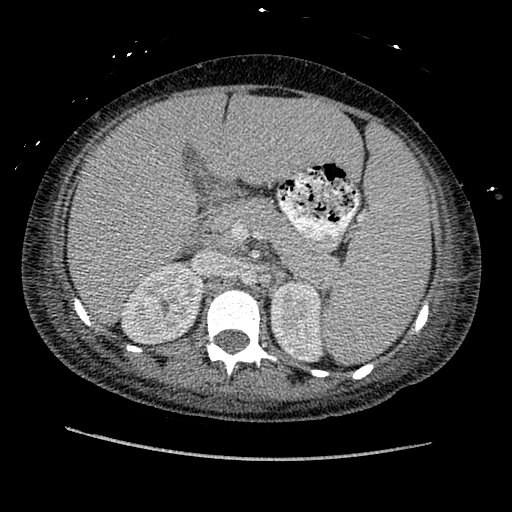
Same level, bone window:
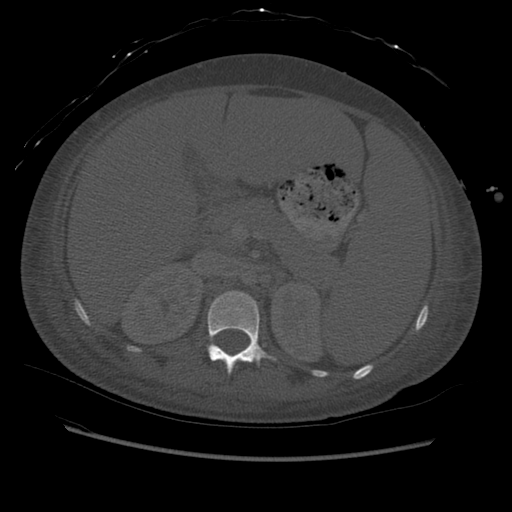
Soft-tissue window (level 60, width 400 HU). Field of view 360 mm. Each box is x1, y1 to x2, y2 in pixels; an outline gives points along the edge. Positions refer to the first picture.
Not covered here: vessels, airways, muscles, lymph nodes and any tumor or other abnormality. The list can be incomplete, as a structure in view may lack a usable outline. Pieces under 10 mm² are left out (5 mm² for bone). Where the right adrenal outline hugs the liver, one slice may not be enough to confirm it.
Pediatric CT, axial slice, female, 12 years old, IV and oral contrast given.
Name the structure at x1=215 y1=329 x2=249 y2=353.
Spinal canal.
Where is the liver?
Outline [205, 93, 310, 98, 333, 106, 353, 123, 361, 138, 361, 181, 358, 182, 345, 167, 333, 160, 300, 167, 286, 173, 272, 185, 249, 184, 232, 177, 213, 180, 200, 151, 192, 143, 185, 144, 181, 162, 197, 202, 187, 243, 179, 254, 144, 274, 127, 296, 118, 320, 112, 325, 104, 325, 94, 318, 80, 299, 67, 264, 67, 225, 80, 175, 101, 141, 126, 118, 164, 100].
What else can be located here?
- Gallbladder: outline [186, 146, 189, 146, 197, 153, 207, 171, 209, 182, 208, 203, 204, 208, 201, 207, 199, 204, 198, 197, 194, 187, 183, 165, 182, 155]
- Spleen: outline [370, 121, 379, 122, 396, 134, 423, 171, 429, 202, 432, 260, 421, 302, 396, 341, 365, 362, 341, 364, 326, 351, 322, 310, 340, 275, 350, 237, 364, 206, 363, 175, 369, 154, 364, 129]
- Stomach: x1=213 y1=180 x2=244 y2=203; outline [329, 161, 341, 166, 351, 176, 359, 190, 360, 205, 339, 245, 332, 251, 323, 252, 311, 245, 282, 215, 277, 206, 276, 191, 286, 176]
- Pancreas: outline [241, 203, 263, 204, 273, 208, 315, 251, 334, 257, 339, 262, 339, 273, 332, 286, 322, 289, 297, 278, 283, 264, 272, 243, 251, 227, 234, 225, 219, 232, 209, 231, 205, 227, 205, 218, 210, 212]
- Duodenum: x1=189 y1=217 x2=204 y2=246
- Right kidney: outline [173, 262, 184, 264, 201, 277, 202, 295, 195, 319, 188, 330, 177, 338, 158, 344, 137, 343, 122, 328, 122, 312, 142, 278, 156, 268]
- Left kidney: outline [293, 281, 309, 284, 320, 296, 320, 325, 324, 354, 314, 362, 302, 361, 287, 353, 276, 341, 271, 328, 272, 298, 279, 287]
- Bones: x1=74 y1=299 x2=90 y2=325; x1=127 y1=346 x2=141 y2=352; outline [232, 290, 246, 293, 257, 304, 259, 314, 257, 343, 263, 351, 275, 359, 262, 357, 259, 364, 254, 360, 251, 362, 238, 360, 231, 372, 228, 373, 222, 360, 212, 361, 210, 359, 207, 347, 213, 343, 226, 353, 233, 355, 244, 349, 249, 344, 250, 338, 243, 330, 228, 328, 218, 332, 211, 340, 208, 333, 207, 316, 211, 303, 221, 294]; x1=311 y1=370 x2=327 y2=377; x1=353 y1=364 x2=373 y2=379; outline [425, 305, 427, 306, 428, 312, 427, 318, 424, 324, 418, 330, 416, 330, 415, 322, 421, 309]
- Skin surface: outline [240, 54, 277, 54, 309, 60, 342, 72, 388, 97, 422, 128, 440, 151, 462, 185, 471, 208, 481, 252, 481, 278, 475, 313, 465, 337, 438, 370, 369, 409, 291, 423, 219, 421, 162, 411, 110, 393, 76, 375, 46, 345, 28, 312, 21, 271, 26, 224, 44, 173, 68, 137, 95, 112, 141, 84, 200, 62]